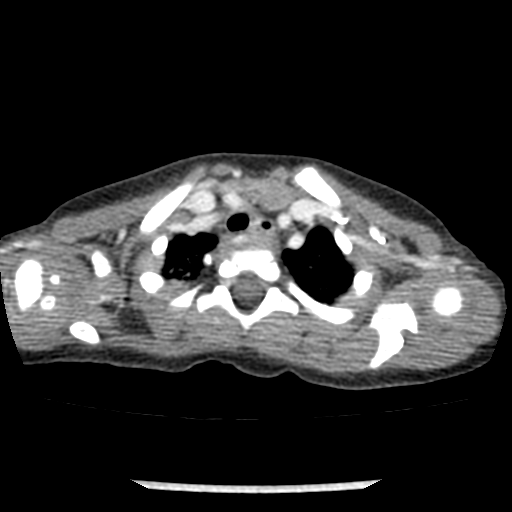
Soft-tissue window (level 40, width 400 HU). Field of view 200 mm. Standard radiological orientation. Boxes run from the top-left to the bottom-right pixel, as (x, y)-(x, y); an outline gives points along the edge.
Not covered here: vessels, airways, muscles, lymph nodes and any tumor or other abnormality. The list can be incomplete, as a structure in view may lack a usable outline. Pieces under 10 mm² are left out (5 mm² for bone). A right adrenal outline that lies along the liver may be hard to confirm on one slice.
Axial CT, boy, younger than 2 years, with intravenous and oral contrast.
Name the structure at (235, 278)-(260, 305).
Spinal canal.
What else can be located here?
Right lung: outline (180, 232) (189, 234) (208, 232) (214, 234) (218, 241) (214, 250) (203, 258) (203, 266) (200, 271) (195, 277) (190, 279) (168, 278) (162, 274) (162, 265) (168, 243) (175, 234)
Left lung: outline (317, 228) (323, 228) (329, 233) (352, 273) (348, 286) (328, 300) (305, 290) (297, 282) (284, 259) (291, 251) (298, 250) (305, 243) (310, 233)
Esophagus: (252, 217)-(273, 233)
Bones: outline (26, 260) (34, 260) (41, 266) (42, 272) (40, 275) (42, 287) (39, 297) (30, 306) (25, 309) (22, 309) (18, 303) (18, 296) (16, 293) (14, 281) (16, 278) (16, 272); (40, 296)-(54, 309); (70, 321)-(98, 343); (92, 252)-(110, 276); outline (185, 184) (190, 184) (191, 186) (187, 194) (171, 213) (152, 231) (142, 231) (140, 228) (142, 221) (152, 207) (178, 187); (140, 271)-(163, 293); (151, 235)-(167, 255); (171, 289)-(196, 307); outline (219, 285) (224, 285) (227, 288) (235, 309) (240, 314) (245, 316) (252, 314) (258, 308) (271, 287) (277, 288) (281, 293) (295, 303) (298, 310) (295, 314) (288, 311) (274, 310) (247, 327) (245, 327) (238, 318) (218, 304) (199, 311) (197, 307) (197, 300) (202, 296) (211, 294); outline (246, 250) (269, 251) (273, 258) (272, 261) (276, 264) (279, 271) (277, 278) (274, 280) (266, 280) (250, 269) (243, 269) (230, 277) (224, 277) (219, 273) (220, 265) (225, 260) (230, 260) (235, 252) (242, 252); outline (290, 283) (292, 283) (314, 301) (330, 307) (348, 309) (351, 311) (352, 316) (343, 323) (339, 324) (335, 324) (319, 317) (310, 311) (290, 291); outline (309, 167) (313, 168) (334, 191) (339, 199) (339, 205) (337, 207) (324, 203) (297, 183) (295, 180) (295, 176) (303, 169); (334, 228)-(352, 253); (354, 270)-(371, 296); outline (403, 303) (406, 303) (411, 308) (417, 323) (417, 331) (412, 332) (406, 328) (402, 329) (400, 333) (403, 339) (403, 344) (400, 349) (379, 365) (372, 367) (370, 363) (376, 354) (379, 345) (378, 331) (370, 326) (372, 318) (378, 310) (378, 307) (382, 304)
Skin surface: outline (218, 152) (278, 153) (318, 158) (381, 182) (426, 207) (496, 274) (506, 291) (505, 315) (486, 359) (470, 371) (434, 382) (347, 390) (292, 377) (252, 375) (219, 364) (163, 372) (92, 363) (39, 363) (27, 358) (18, 347) (1, 309) (4, 304) (0, 281) (1, 235) (36, 222) (84, 192) (181, 158)